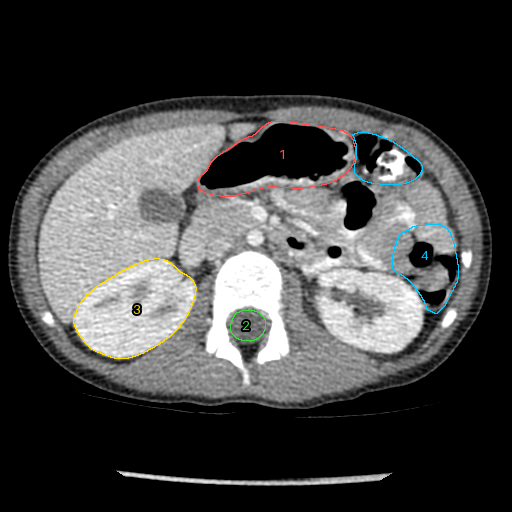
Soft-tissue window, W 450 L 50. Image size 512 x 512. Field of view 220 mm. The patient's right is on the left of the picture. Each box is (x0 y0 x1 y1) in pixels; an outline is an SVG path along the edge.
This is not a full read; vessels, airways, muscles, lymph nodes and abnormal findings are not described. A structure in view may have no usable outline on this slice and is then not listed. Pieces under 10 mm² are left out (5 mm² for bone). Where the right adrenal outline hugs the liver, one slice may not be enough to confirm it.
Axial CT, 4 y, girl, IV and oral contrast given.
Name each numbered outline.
1: stomach
2: vertebral canal
3: right kidney
4: large bowel
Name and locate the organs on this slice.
- Liver: outline M240 122L255 123L254 131L233 140L226 135L184 190L176 193L160 187H147L137 196L136 213L141 220L158 225L177 224L172 253L144 257L106 276L83 295L69 321L64 324L44 291L38 257L44 215L63 184L91 158L129 138L175 128Z
- Right kidney: outline M153 258L167 260L195 284L193 302L183 322L162 342L132 357L114 358L91 349L73 323L81 300L118 272Z
- Gallbladder: outline M153 189H159L166 193H173L179 196L185 204V213L181 217L169 221H151L142 218L138 213V202L140 195L143 192Z
- Duodenum: outline M209 200H228L241 204L250 212L256 223L247 231L236 236L215 239L207 248L201 261L196 266L188 268L179 258L181 239L197 207L202 202Z
- Stomach: outline M271 121L343 130L353 139V164L336 180L309 187L268 186L234 196L212 195L198 188V178L217 155Z
- Vertebral canal: outline M248 309L259 312L265 319V329L263 333L258 338L250 341L238 339L230 331V323L234 314L241 310Z
- Small bowel: outline M422 173L443 198L445 220L417 222L403 227L389 253V271L372 266L335 264L309 277L275 254L267 231L273 189L307 190L329 186L340 180L375 186H405Z
- Left kidney: outline M336 268L386 273L410 287L421 312V325L412 341L395 351L376 353L349 345L331 334L320 317L315 289L322 274Z
- Large bowel: outline M357 132H368L393 141L421 163L422 170L420 174L415 179L400 184H379L362 180L354 173L356 144L352 134Z; outline M425 224H440L448 229L453 239L458 264L457 282L445 305L437 313L428 310L414 286L392 268V254L398 236L412 226Z
- Bone: (44 313 51 323); outline M249 251L263 254L279 269L281 289L277 312L287 338L288 351L279 359L260 363L257 360L258 354L267 343L272 320L266 312L251 305L236 308L229 313L225 325L229 341L240 354L242 367L239 368L228 359L217 357L215 352L210 353L206 347L212 327L214 288L219 269L229 258Z; (442 309 456 326); (462 252 471 266)
- Body surface (skin): outline M262 94L325 95L377 106L419 122L458 155L479 188L491 232L487 290L465 336L441 364L413 382L312 409L141 401L101 390L70 374L32 334L19 311L10 282V223L16 198L29 173L67 135L111 112L165 98Z